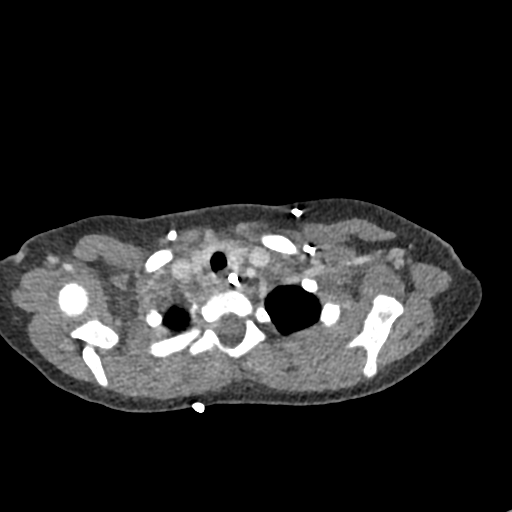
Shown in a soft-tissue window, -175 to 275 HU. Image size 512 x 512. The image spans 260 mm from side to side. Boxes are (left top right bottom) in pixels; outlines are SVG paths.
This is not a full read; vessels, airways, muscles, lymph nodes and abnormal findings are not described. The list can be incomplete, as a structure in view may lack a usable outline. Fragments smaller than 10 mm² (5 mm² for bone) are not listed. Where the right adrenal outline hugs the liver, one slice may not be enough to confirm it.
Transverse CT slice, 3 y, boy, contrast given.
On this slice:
Right lung: (163 306 188 330)
Esophagus: (216 269 250 292)
Spinal canal: (217 314 245 345)
Left lung: (266 286 319 333)
Bones: (58 283 87 315); outline M94 319L102 325L111 329L117 335V341L109 348H102L97 345L91 346L100 360L107 381L105 385H102L97 380L91 369L84 361L82 352L84 348L89 344L85 340L78 337H73L71 335L74 330Z; (145 250 172 271); (146 310 161 327); outline M193 329L198 330V334L183 348L177 351H173L165 356H157L151 352V346L154 343L190 332Z; outline M248 320H250L254 324L263 334L264 337L244 353L238 356H233L226 351L222 350L215 344L210 349H206L195 354H193L190 351L191 346L203 336L207 329H210L216 335L222 347L231 349L235 348L242 342L245 337L246 322Z; (201 291 251 322); (256 307 269 321); (265 236 293 251); (302 278 317 291); (321 303 339 325); outline M378 295L392 297L401 305L403 311L392 322L387 337L377 353L375 372L368 376L363 370L367 361V350L362 345L351 347L349 344L363 331L365 320L373 307L374 299Z
Skin surface: outline M321 198L361 200L418 224L445 241L479 283V303L466 324L421 367L381 391L317 405L223 404L201 409L130 412L94 403L58 387L1 341V257L42 232L100 215L147 217L223 204H283Z